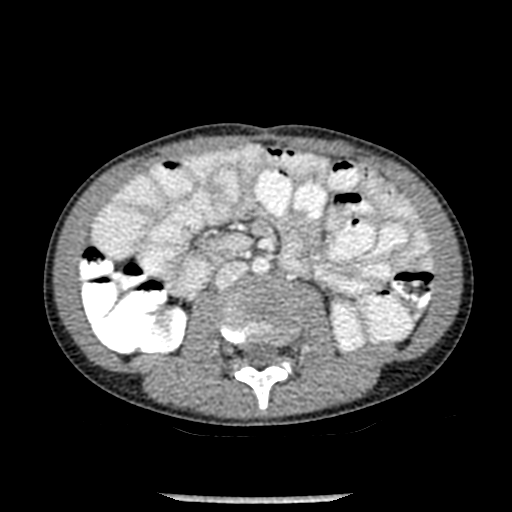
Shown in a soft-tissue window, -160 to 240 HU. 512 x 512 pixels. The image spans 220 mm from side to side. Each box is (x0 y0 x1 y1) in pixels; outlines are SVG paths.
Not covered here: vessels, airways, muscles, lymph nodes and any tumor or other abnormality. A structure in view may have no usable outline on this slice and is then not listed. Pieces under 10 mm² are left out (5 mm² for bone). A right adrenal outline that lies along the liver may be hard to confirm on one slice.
CT, axial slice, 5-year-old boy, with intravenous and oral contrast.
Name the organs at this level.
Small intestine and large intestine.
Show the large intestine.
Outline M87 243L113 260L135 258L145 272L163 282L186 314L184 334L176 349L167 354H124L109 349L98 339L88 321L77 276L80 252Z; (390 268 434 317); 18.2 cm².
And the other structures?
Small intestine: outline M249 143L283 145L331 159L357 160L386 178L410 203L427 234L432 267H399L388 278L389 292L413 318V327L405 339L368 344L352 352L340 353L332 332L330 290L323 284L290 275L278 268L280 237L275 227L264 218L211 227L194 238L191 244L196 246L225 232L235 231L247 236L252 243L222 260L211 273L203 292L193 299L176 295L166 281L147 270L135 254L114 258L92 240L91 225L99 210L148 167L170 157Z; 71.8 cm²
Bones: (222 329 243 343); outline M285 364H287L289 368L287 376L282 380L274 382L270 386L268 391L267 406L264 409L260 408L258 398L253 388L249 384L237 379L234 375L237 371L244 367H251L258 372H262L266 368L271 366H278L284 369Z
Skin surface: outline M224 122L303 124L349 134L400 155L438 189L464 234L472 265L473 293L467 322L456 345L431 375L395 397L350 413L292 425L239 428L195 423L143 409L103 390L71 363L53 335L43 294L46 253L65 205L91 174L119 154L173 132Z